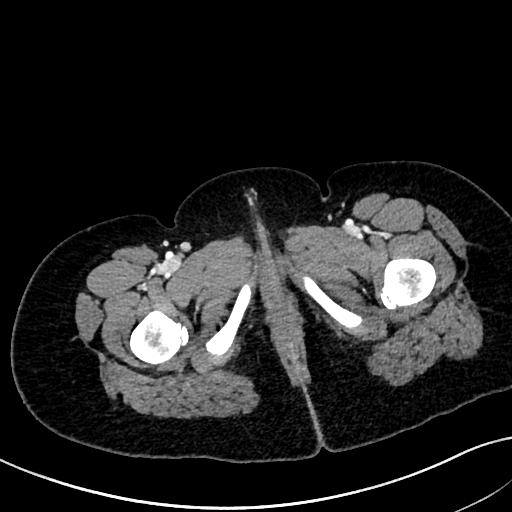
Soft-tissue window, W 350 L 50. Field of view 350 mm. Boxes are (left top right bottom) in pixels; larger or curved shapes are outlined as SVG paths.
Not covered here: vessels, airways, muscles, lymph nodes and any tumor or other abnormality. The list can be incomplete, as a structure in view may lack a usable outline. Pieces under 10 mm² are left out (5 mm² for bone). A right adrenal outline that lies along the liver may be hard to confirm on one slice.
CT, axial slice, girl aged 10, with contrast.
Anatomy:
[{"structure": "right proximal femur", "location": ["(130 310 188 363)"]},
{"structure": "left proximal femur", "location": ["(381 259 435 307)"]},
{"structure": "other bones", "location": ["outline M245 285L249 287V300L238 324L232 342L223 353L219 355L213 354L208 351L206 344L227 322L234 308L238 295Z", "outline M307 277L312 280L334 303L345 310L355 314L361 319V321L353 327H348L339 322L309 293L304 281V279Z"]},
{"structure": "skin surface", "location": ["outline M390 160L428 162L452 170L476 184L510 212L509 390L482 397L382 443L346 453L323 451L301 461L269 463L119 457L61 438L28 410L12 374V329L30 278L48 253L62 241L80 230L120 216L141 214L167 222L197 187L235 170L282 167L302 172L321 182L345 166Z"]}]